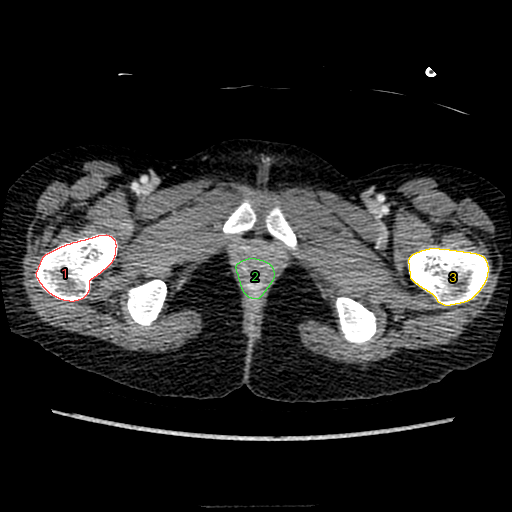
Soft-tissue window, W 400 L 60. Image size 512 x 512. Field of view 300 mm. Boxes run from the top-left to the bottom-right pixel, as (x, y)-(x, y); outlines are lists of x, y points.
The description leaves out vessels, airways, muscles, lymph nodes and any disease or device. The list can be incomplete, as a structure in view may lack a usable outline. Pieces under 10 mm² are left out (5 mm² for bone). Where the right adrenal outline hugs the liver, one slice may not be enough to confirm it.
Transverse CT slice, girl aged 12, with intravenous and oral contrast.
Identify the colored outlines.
1: upper right femur
2: rectum
3: upper left femur
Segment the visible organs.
The rectum is at (235, 258)-(274, 298). Upper right femur: outline (106, 234) (115, 240) (114, 258) (105, 269) (89, 281) (89, 290) (83, 298) (74, 301) (63, 300) (49, 293) (42, 286) (35, 273) (45, 254) (72, 242). The upper left femur is at outline (429, 248) (470, 252) (483, 256) (487, 262) (488, 272) (480, 290) (471, 299) (464, 302) (450, 305) (438, 302) (431, 293) (410, 278) (409, 257). Remaining bones at (127, 279)-(166, 325); (223, 203)-(255, 233); outline (276, 208) (279, 210) (283, 219) (295, 235) (296, 241) (293, 246) (288, 245) (268, 230) (266, 221) (271, 212); (336, 297)-(376, 343). Body surface (skin): outline (238, 138) (299, 146) (353, 177) (393, 164) (427, 162) (463, 168) (490, 182) (501, 193) (510, 211) (511, 240) (510, 299) (491, 352) (480, 363) (452, 373) (429, 387) (374, 399) (282, 403) (245, 390) (216, 399) (182, 399) (145, 393) (79, 369) (14, 330) (1, 299) (1, 211) (13, 184) (33, 164) (59, 150) (86, 144) (122, 146) (161, 158) (177, 159).